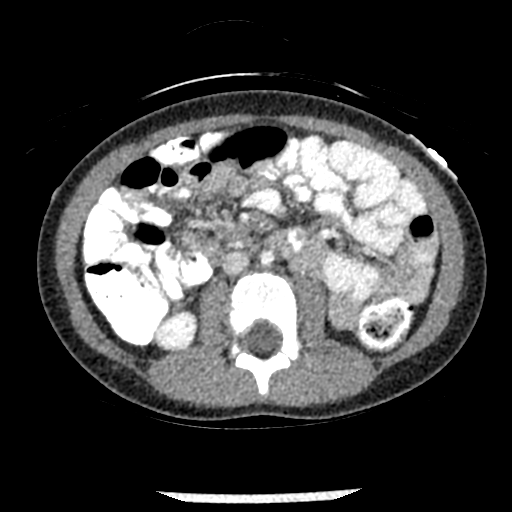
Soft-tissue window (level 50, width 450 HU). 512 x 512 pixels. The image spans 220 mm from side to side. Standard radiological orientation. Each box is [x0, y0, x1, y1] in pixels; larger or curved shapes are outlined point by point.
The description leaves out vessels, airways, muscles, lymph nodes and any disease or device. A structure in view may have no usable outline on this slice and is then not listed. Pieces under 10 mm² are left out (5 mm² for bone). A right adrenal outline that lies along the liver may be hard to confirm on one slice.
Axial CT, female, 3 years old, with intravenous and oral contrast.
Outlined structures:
- Small intestine: outline 312,134 318,134 329,145 345,139 370,148 396,166 423,196 435,219 440,245 429,294 420,304 392,294 373,295 363,302 353,330 334,329 327,318 329,298 326,284 291,270 273,249 252,236 227,242 209,280 189,293 166,267 110,257 82,265 81,242 88,214 107,184 134,158 147,154 167,167 203,158 213,166 230,167 246,175 278,159 293,136 303,138; 74.4 cm²
- Large intestine: outline 100,260 132,262 167,270 183,289 183,299 167,310 155,327 152,340 146,345 136,345 120,338 91,299 83,271 86,265; outline 258,123 274,123 284,127 289,133 289,140 275,159 264,162 246,173 231,165 213,164 203,153 191,161 175,165 166,165 148,153 155,146 174,138 217,130 226,130 228,135 239,128; outline 376,296 397,297 411,303 416,308 413,323 404,342 389,352 376,353 367,351 356,336 362,309 371,298; 23.8 cm²
- Right kidney: [155, 311, 197, 350]; 2.4 cm²
- Bones: outline 265,272 284,279 291,289 295,299 295,331 299,347 297,356 287,367 276,370 269,377 267,391 261,393 254,375 249,370 238,367 236,358 244,352 260,360 269,359 280,351 282,333 274,323 264,318 256,319 237,333 230,323 230,312 231,295 238,281 244,276
- Skin surface: outline 251,88 286,89 333,98 363,108 405,130 444,160 475,214 484,246 486,281 482,304 468,337 456,354 429,379 363,413 331,421 276,417 198,421 158,413 120,397 87,372 64,346 44,309 37,276 38,241 50,200 70,171 110,134 152,110 203,94